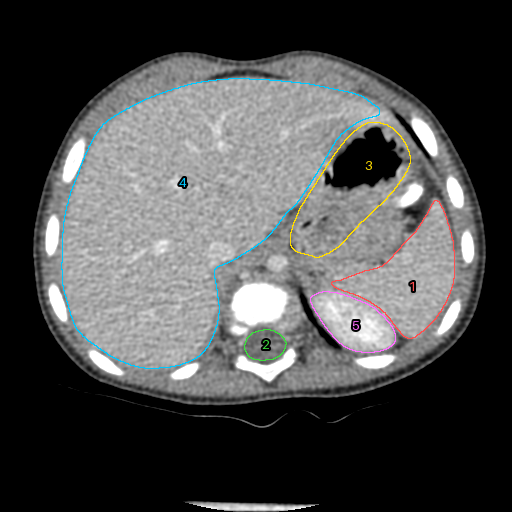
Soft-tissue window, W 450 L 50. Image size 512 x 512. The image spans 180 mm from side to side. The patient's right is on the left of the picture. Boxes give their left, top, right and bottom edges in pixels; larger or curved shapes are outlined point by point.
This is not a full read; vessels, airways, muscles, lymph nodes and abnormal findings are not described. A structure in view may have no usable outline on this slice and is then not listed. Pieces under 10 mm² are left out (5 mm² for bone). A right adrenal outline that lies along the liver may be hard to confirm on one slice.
Axial CT, girl, younger than 2 years, IV and oral contrast given.
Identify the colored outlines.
1: spleen
2: spinal canal
3: stomach
4: liver
5: left kidney
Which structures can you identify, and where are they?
Spinal canal: outline (263, 329) (274, 330) (279, 333) (286, 342) (283, 352) (273, 359) (253, 359) (247, 355) (244, 349) (246, 338) (252, 332). The liver is at outline (228, 78) (291, 81) (348, 91) (377, 106) (379, 114) (357, 122) (340, 135) (300, 199) (264, 240) (214, 270) (219, 313) (215, 331) (205, 350) (196, 358) (175, 366) (144, 368) (130, 365) (108, 355) (82, 336) (70, 315) (61, 269) (63, 221) (70, 191) (88, 146) (108, 119) (167, 90). Spleen: outline (434, 200) (439, 201) (443, 208) (453, 240) (453, 284) (436, 318) (415, 337) (407, 338) (378, 307) (334, 287) (331, 282) (385, 263) (416, 230). Stomach at outline (367, 122) (387, 124) (401, 136) (410, 155) (407, 171) (387, 198) (338, 247) (319, 257) (295, 251) (290, 245) (290, 232) (300, 206) (340, 145). Large intestine at left=397, top=180, right=423, bottom=207. The left kidney is at outline (322, 291) (344, 294) (374, 307) (392, 326) (395, 333) (394, 343) (386, 349) (374, 352) (355, 351) (343, 346) (327, 330) (310, 302) (312, 295). Bones: left=45, top=215, right=59, bottom=254; left=48, top=285, right=66, bottom=321; left=62, top=139, right=84, bottom=181; left=89, top=350, right=122, bottom=375; left=171, top=363, right=197, bottom=379; outline (252, 283) (266, 283) (285, 292) (287, 296) (286, 302) (283, 306) (283, 311) (278, 318) (271, 321) (258, 322) (254, 325) (250, 325) (236, 318) (231, 307) (233, 296) (242, 286); left=236, top=349, right=295, bottom=380; left=357, top=354, right=393, bottom=368; left=412, top=117, right=437, bottom=155; left=436, top=300, right=460, bottom=334; left=446, top=177, right=463, bottom=207; left=461, top=231, right=473, bottom=262. Skin surface: outline (297, 50) (332, 54) (381, 74) (416, 97) (447, 134) (473, 185) (484, 230) (484, 273) (469, 323) (444, 353) (418, 371) (383, 387) (344, 397) (202, 407) (131, 393) (93, 378) (71, 360) (50, 331) (38, 300) (33, 268) (33, 233) (40, 196) (52, 161) (70, 125) (83, 107) (108, 84) (160, 56) (197, 52) (230, 58) (255, 58).